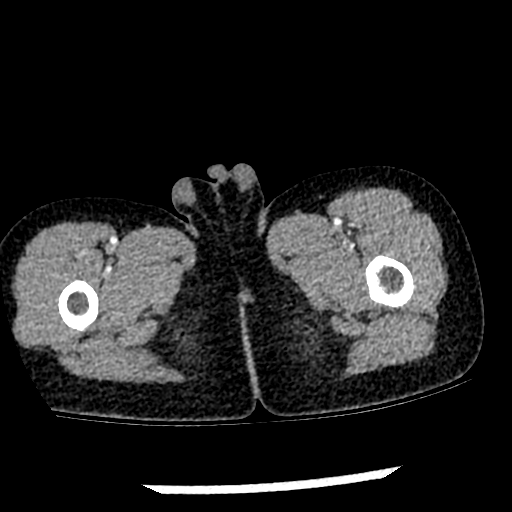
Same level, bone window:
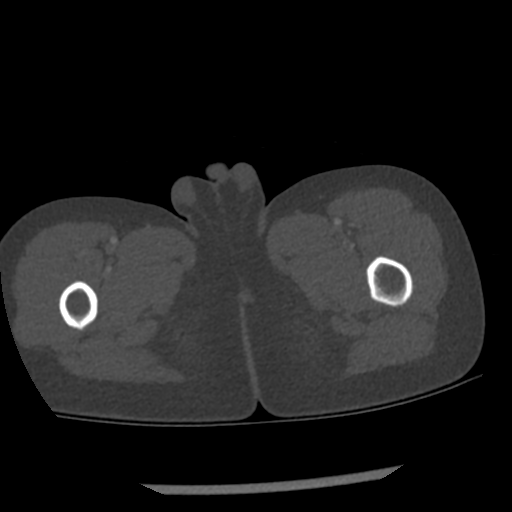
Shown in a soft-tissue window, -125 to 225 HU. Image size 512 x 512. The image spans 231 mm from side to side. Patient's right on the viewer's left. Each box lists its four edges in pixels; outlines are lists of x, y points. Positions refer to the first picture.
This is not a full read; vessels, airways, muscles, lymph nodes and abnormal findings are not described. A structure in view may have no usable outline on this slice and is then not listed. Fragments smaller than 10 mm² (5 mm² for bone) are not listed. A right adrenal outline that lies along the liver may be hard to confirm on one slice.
Pediatric CT, axial slice, 4 y, male, IV contrast given.
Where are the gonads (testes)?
At left=173, top=179, right=195, bottom=205; left=233, top=164, right=256, bottom=190; 1.9 cm².
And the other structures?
- Bones: left=58, top=280, right=98, bottom=330; left=365, top=255, right=414, bottom=306
- Skin surface: outline (241, 161) (255, 169) (256, 177) (270, 192) (280, 192) (324, 172) (359, 166) (399, 168) (435, 187) (447, 200) (463, 228) (481, 287) (483, 335) (470, 368) (450, 383) (418, 395) (313, 417) (288, 418) (258, 412) (234, 421) (133, 421) (76, 415) (51, 405) (24, 362) (1, 302) (1, 234) (33, 210) (68, 198) (104, 197) (161, 204) (169, 198) (171, 186) (179, 177) (199, 176)